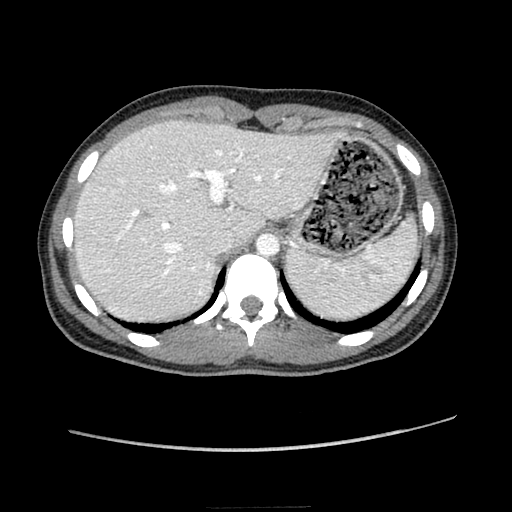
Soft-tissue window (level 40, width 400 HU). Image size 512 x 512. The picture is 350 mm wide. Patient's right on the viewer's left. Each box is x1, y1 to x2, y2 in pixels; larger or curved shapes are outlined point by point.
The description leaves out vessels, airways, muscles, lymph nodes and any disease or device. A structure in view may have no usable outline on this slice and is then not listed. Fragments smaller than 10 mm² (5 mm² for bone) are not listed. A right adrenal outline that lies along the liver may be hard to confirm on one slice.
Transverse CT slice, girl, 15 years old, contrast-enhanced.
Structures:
Spinal canal: outline [251, 295, 259, 298, 262, 304, 261, 308, 257, 312, 252, 314, 247, 313, 241, 307, 242, 300, 245, 297]
Right lung: x1=142 y1=324 x2=163 y2=331; x1=217 y1=276 x2=222 y2=286
Left lung: outline [412, 277, 412, 281, 404, 293, 402, 299, 390, 313, 388, 313, 376, 323, 368, 327, 362, 327, 355, 331, 340, 331, 308, 318, 300, 312, 298, 312, 293, 307, 287, 297, 286, 291, 286, 289, 288, 289, 295, 299, 295, 301, 312, 317, 316, 318, 319, 321, 328, 323, 331, 326, 332, 324, 347, 324, 349, 322, 356, 322, 383, 308, 405, 288, 405, 286]
Liver: outline [166, 121, 204, 122, 281, 135, 346, 133, 332, 145, 308, 200, 299, 210, 268, 219, 248, 239, 215, 258, 211, 288, 200, 307, 177, 319, 130, 321, 110, 313, 82, 279, 74, 241, 76, 206, 88, 178, 114, 145, 137, 130]
Spleen: outline [409, 212, 413, 213, 417, 225, 415, 255, 404, 281, 385, 301, 361, 315, 337, 320, 315, 313, 298, 298, 287, 273, 286, 251, 289, 248, 317, 256, 326, 263, 337, 262, 388, 236]
Stomach: outline [349, 135, 371, 140, 389, 157, 401, 181, 402, 199, 397, 215, 377, 238, 354, 253, 330, 256, 304, 247, 286, 232, 285, 227, 309, 203, 336, 142]
Skeleton: outline [67, 217, 72, 221, 73, 227, 73, 237, 71, 244, 69, 246, 67, 246, 64, 243, 62, 235, 62, 224]; outline [76, 284, 82, 286, 94, 301, 98, 311, 97, 315, 92, 313, 81, 302, 75, 290]; outline [92, 152, 97, 152, 97, 161, 90, 174, 83, 181, 80, 182, 78, 181, 77, 177, 80, 166]; outline [130, 333, 138, 333, 151, 336, 159, 343, 155, 346, 149, 347, 139, 346, 129, 339, 128, 334]; outline [246, 254, 257, 255, 270, 263, 276, 274, 277, 292, 283, 293, 293, 313, 292, 316, 287, 314, 276, 297, 274, 305, 277, 312, 272, 320, 264, 323, 257, 330, 251, 345, 248, 344, 247, 334, 242, 327, 228, 317, 223, 317, 228, 307, 226, 300, 213, 317, 201, 323, 194, 321, 214, 304, 220, 292, 224, 290, 231, 265] with a hole [250, 294, 263, 302, 258, 312, 262, 318, 253, 322, 240, 318, 244, 314, 240, 302]; outline [365, 331, 371, 332, 372, 336, 362, 344, 348, 346, 339, 343, 339, 340, 346, 335]; outline [398, 145, 403, 146, 407, 149, 417, 160, 420, 167, 420, 171, 418, 174, 412, 172, 400, 159, 397, 151]; outline [424, 270, 427, 273, 425, 283, 415, 299, 407, 304, 409, 291, 419, 274]; outline [425, 202, 428, 202, 430, 204, 434, 213, 434, 225, 430, 232, 425, 228, 422, 220, 421, 211, 422, 206]
Outer skin contour: outline [198, 84, 309, 88, 350, 94, 381, 108, 422, 145, 439, 170, 451, 200, 457, 251, 453, 275, 441, 308, 417, 339, 388, 357, 317, 375, 191, 376, 155, 371, 93, 353, 73, 343, 59, 329, 46, 304, 38, 257, 40, 219, 58, 176, 81, 143, 125, 105, 159, 90]